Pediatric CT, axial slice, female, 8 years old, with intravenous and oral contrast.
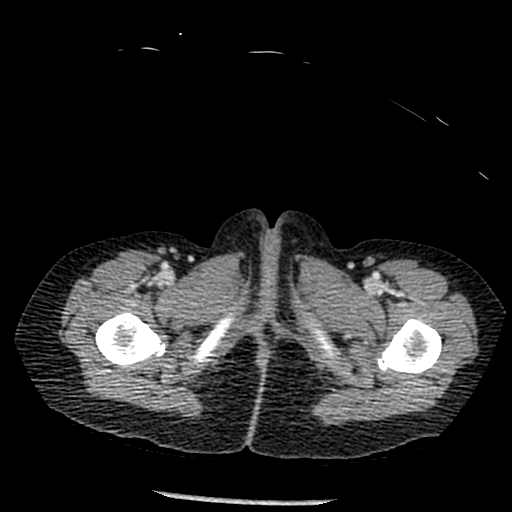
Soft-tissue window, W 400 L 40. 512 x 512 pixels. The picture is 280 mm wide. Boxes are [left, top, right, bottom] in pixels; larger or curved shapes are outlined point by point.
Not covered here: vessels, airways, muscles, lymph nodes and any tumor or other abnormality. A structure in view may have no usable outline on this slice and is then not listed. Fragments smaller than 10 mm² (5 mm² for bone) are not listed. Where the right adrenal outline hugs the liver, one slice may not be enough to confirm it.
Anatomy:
Right proximal femur: outline 124,313 130,313 138,318 157,336 163,344 163,352 161,354 146,357 132,363 118,363 112,361 103,353 96,342 98,330 109,320. Left proximal femur at outline 410,320 424,324 437,333 441,343 437,357 427,368 419,371 383,370 379,366 380,358 395,336. Other bones at outline 228,318 228,325 225,328 223,335 219,337 217,343 213,348 213,350 217,354 217,359 209,361 199,361 196,357 193,357 198,354 201,345 212,331 221,321. Skin surface: outline 244,210 255,210 272,217 301,212 314,219 334,242 344,246 373,239 433,246 460,258 486,281 501,305 499,332 477,383 444,428 430,437 401,447 354,459 284,459 249,452 193,454 137,439 89,431 65,418 45,400 22,359 16,331 30,296 61,257 85,244 137,232 170,232 195,242 205,242 228,218.